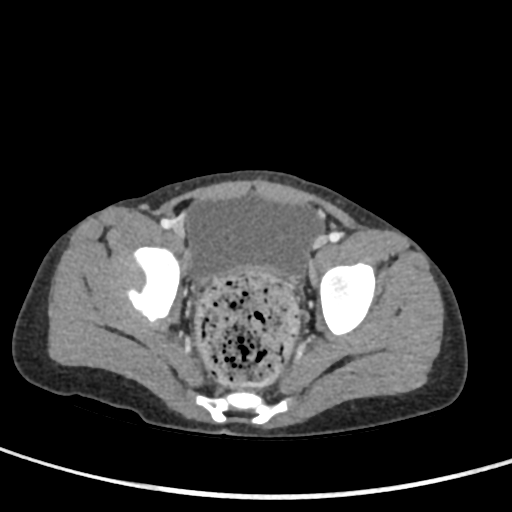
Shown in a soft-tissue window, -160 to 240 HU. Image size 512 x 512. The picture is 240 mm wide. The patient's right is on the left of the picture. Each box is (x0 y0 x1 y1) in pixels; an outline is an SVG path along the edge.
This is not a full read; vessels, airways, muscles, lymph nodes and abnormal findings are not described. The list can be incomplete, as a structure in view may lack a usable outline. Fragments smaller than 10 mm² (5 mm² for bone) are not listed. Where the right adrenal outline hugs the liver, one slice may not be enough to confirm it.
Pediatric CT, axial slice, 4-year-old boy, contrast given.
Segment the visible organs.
Bladder at outline M248 191L269 198L304 202L317 211L324 226L310 246L303 273L290 277L265 267L247 266L206 280L194 278L190 271L185 224L189 206L201 198Z. The rectum is at outline M245 269L271 272L291 290L298 306L299 330L285 365L272 382L258 388L233 389L219 384L206 369L196 343L193 317L196 305L207 288L219 279Z. The bone is at outline M143 247L167 250L177 262L179 268L178 285L169 310L165 316L156 318L153 321L133 305L128 294L131 290L140 293L146 284V273L134 255L138 249Z; outline M235 393L253 394L260 399L261 403L264 406L269 408H272L284 401L286 403V409L275 413L263 423H255L252 420L259 414L254 407L243 408L229 403L227 405V408L221 412L225 419L223 421H216L212 417L211 413L196 401L198 396H202L210 400H216L225 399Z; outline M358 263L368 265L372 269L374 276L373 295L362 320L349 331L335 334L328 327L323 315L320 295L322 278L332 268L352 266Z. The body surface (skin) is at outline M234 170L279 171L331 188L399 228L428 254L453 291L466 338L465 381L449 405L415 421L348 435L283 441L225 439L157 429L125 411L95 401L45 393L23 377L12 353L16 319L42 260L64 232L114 202L181 180Z.